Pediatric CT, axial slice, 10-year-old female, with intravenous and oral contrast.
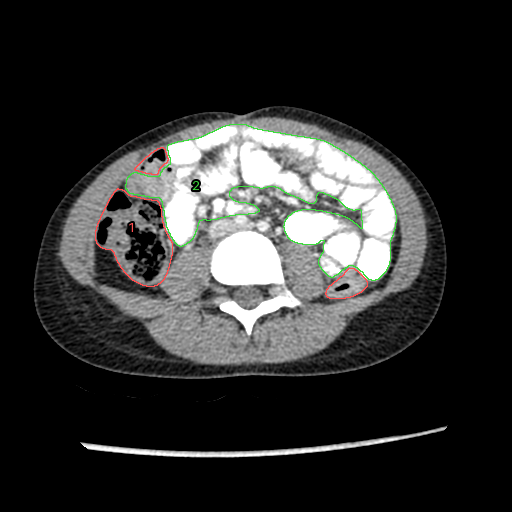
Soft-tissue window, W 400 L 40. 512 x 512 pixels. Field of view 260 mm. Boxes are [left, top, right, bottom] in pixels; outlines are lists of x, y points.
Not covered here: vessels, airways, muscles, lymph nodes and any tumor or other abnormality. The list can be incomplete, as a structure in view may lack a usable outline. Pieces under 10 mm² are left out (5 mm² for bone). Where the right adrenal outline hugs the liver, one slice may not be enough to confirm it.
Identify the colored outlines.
1: large intestine
2: small intestine
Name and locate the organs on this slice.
| Label | Position |
|---|---|
| Small intestine | outline 229,124 246,124 324,140 369,169 389,195 396,214 386,271 378,279 371,280 349,265 333,277 328,276 318,264 324,241 302,244 290,240 283,227 285,219 294,211 315,209 345,216 361,228 361,211 349,209 322,192 317,194 314,203 308,203 274,186 232,188 229,195 234,200 253,204 259,211 200,220 193,238 182,246 177,245 166,227 161,200 129,193 125,188 126,179 133,172 158,176 170,163 168,144 197,138 |
| Large intestine | outline 117,188 131,196 159,202 163,225 172,242 172,255 167,273 157,285 146,286 132,280 120,267 114,253 96,243 97,223; outline 160,147 163,147 165,149 168,160 159,169 157,174 145,173 134,169 146,156; [325, 268, 367, 298] |
| Bones | outline 240,232 256,233 271,243 279,258 283,281 228,284 215,278 211,271 215,250 223,240; outline 286,291 288,291 298,301 298,303 294,306 282,305 273,311 260,315 254,321 251,331 249,333 247,332 244,325 234,315 223,311 220,308 221,304 228,301 232,301 235,302 241,308 251,310 264,301 283,295 |
| Skin surface | outline 272,106 302,108 348,124 389,149 420,180 439,215 446,256 441,301 425,331 399,353 374,365 342,373 309,376 183,379 132,375 91,365 59,346 40,321 33,285 44,231 67,192 114,150 166,122 202,112 247,112 |